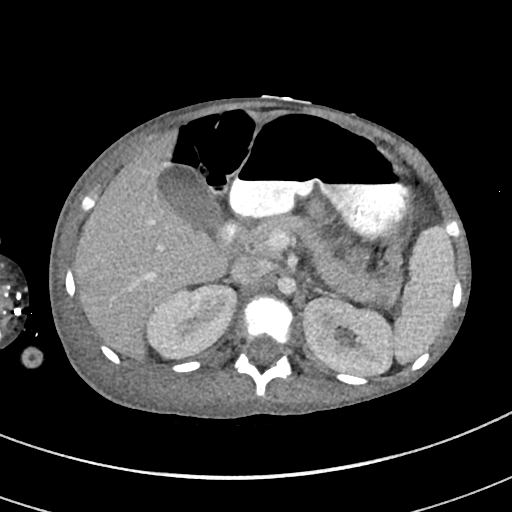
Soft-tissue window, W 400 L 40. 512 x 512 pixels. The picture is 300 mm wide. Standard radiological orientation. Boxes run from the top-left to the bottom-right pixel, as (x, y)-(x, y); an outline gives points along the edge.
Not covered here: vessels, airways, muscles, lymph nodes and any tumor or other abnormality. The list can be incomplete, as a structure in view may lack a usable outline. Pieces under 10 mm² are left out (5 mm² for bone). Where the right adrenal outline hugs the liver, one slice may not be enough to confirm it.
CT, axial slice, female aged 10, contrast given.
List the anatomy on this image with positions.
[{"structure": "liver", "location": ["outline (173, 131) (176, 136) (171, 152) (157, 173) (156, 193) (179, 220) (210, 237) (227, 251) (228, 263) (222, 276) (184, 285) (153, 305) (142, 328) (147, 355) (142, 360) (135, 360) (111, 347) (86, 315) (76, 286) (76, 250) (90, 214) (119, 172) (138, 154)"], "area": "area 59.0 cm²"},
{"structure": "right kidney", "location": ["outline (207, 284) (226, 285) (235, 290) (237, 304) (229, 324) (222, 335) (203, 351) (188, 357) (163, 359) (146, 337) (145, 327) (150, 313) (166, 296) (184, 288) (191, 292)"], "area": "area 17.5 cm²"},
{"structure": "gallbladder", "location": ["outline (173, 164) (184, 165) (193, 169) (213, 194) (222, 215) (215, 233) (208, 234) (183, 220) (161, 198) (157, 188) (159, 175) (166, 167)"], "area": "area 9.9 cm²"},
{"structure": "large bowel", "location": ["outline (233, 108) (253, 112) (257, 116) (257, 124) (245, 157) (225, 196) (220, 197) (193, 167) (184, 163) (168, 162) (178, 137) (179, 124)", "(376, 245)-(406, 310)"], "area": "area 20.8 cm²"},
{"structure": "duodenum", "location": ["(218, 219)-(246, 248)"], "area": "area 2.3 cm²"},
{"structure": "stomach", "location": ["outline (287, 111) (317, 114) (360, 130) (381, 143) (408, 168) (417, 184) (418, 209) (415, 228) (406, 241) (392, 244) (382, 240) (359, 240) (315, 189) (309, 198) (298, 200) (295, 209) (285, 215) (247, 223) (232, 212) (230, 187) (251, 149) (258, 127) (270, 116)"], "area": "area 57.1 cm²"},
{"structure": "pancreas", "location": ["outline (283, 216) (298, 216) (312, 222) (329, 249) (343, 263) (380, 281) (387, 289) (386, 294) (371, 303) (355, 301) (340, 294) (319, 273) (302, 238) (296, 232) (283, 227) (277, 226) (270, 230) (260, 253) (248, 253) (245, 247) (248, 232) (256, 228) (259, 223)"], "area": "area 12.7 cm²"},
{"structure": "vertebral canal", "location": ["(249, 335)-(280, 364)"]},
{"structure": "small bowel", "location": ["outline (314, 192) (325, 200) (342, 226) (357, 241) (364, 244) (387, 244) (379, 256) (375, 274) (345, 262) (332, 250) (312, 220) (302, 215) (293, 214) (298, 207) (298, 202) (308, 201)"], "area": "area 8.7 cm²"},
{"structure": "left kidney", "location": ["outline (319, 297) (339, 300) (357, 309) (372, 309) (387, 320) (392, 336) (392, 360) (386, 371) (373, 376) (336, 371) (312, 352) (304, 335) (303, 315) (306, 305)"], "area": "area 19.2 cm²"},
{"structure": "left adrenal", "location": ["(311, 288)-(336, 297)"]},
{"structure": "spleen", "location": ["outline (433, 214) (440, 219) (452, 249) (454, 283) (451, 300) (444, 321) (430, 345) (411, 361) (400, 363) (394, 354) (394, 329) (410, 276) (412, 249)"], "area": "area 19.5 cm²"},
{"structure": "bone", "location": ["(66, 272)-(74, 294)", "(83, 197)-(93, 209)", "(102, 346)-(119, 363)", "(174, 362)-(199, 372)", "outline (242, 354) (247, 358) (248, 362) (257, 370) (260, 375) (262, 375) (267, 370) (273, 367) (284, 356) (289, 365) (290, 372) (284, 378) (277, 376) (270, 379) (265, 384) (263, 394) (259, 395) (257, 393) (257, 385) (254, 379) (249, 374) (238, 371) (236, 367) (236, 362)", "(245, 298)-(291, 342)", "(338, 374)-(365, 384)", "(412, 354)-(428, 369)", "(447, 222)-(458, 235)", "(452, 283)-(461, 306)"]},
{"structure": "body surface (skin)", "location": ["(1, 255)-(29, 347)", "(22, 346)-(42, 366)", "outline (252, 96) (321, 106) (359, 116) (396, 133) (422, 153) (446, 188) (467, 238) (471, 284) (461, 325) (446, 351) (412, 384) (389, 395) (340, 409) (297, 416) (198, 419) (147, 413) (117, 405) (99, 394) (77, 373) (64, 352) (54, 325) (48, 270) (52, 239) (62, 207) (86, 169) (110, 145) (135, 127) (179, 108)"]}]